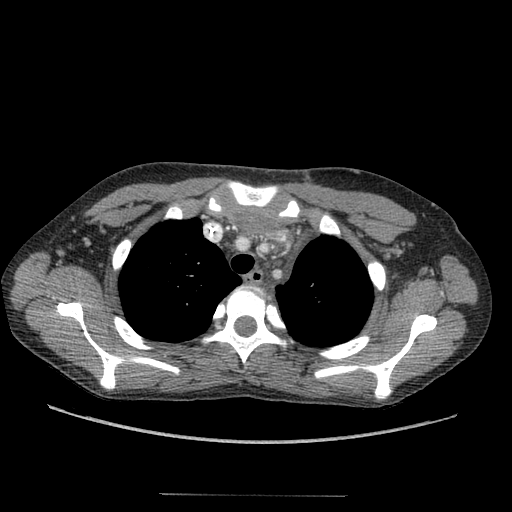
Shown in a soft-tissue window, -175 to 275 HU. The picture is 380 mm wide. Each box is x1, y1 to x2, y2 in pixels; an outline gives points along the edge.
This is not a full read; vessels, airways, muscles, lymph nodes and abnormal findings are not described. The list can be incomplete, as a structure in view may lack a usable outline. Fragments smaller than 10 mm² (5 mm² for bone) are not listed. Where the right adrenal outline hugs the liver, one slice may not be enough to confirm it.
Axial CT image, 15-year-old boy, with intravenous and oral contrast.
Anatomy:
Spinal canal: x1=235 y1=315 x2=255 y2=336
Right lung: outline [193, 218, 201, 223, 202, 236, 221, 251, 227, 268, 240, 278, 240, 283, 217, 303, 205, 330, 194, 337, 182, 341, 145, 337, 128, 322, 124, 312, 119, 287, 124, 265, 136, 243, 155, 226, 169, 220]
Left lung: outline [321, 236, 343, 241, 357, 255, 371, 283, 373, 299, 365, 321, 352, 337, 332, 345, 308, 345, 289, 332, 276, 289, 290, 279, 300, 253]
Esophagus: x1=242 y1=270 x2=263 y2=284
Skeleton: outline [72, 302, 78, 302, 81, 304, 83, 322, 86, 327, 86, 331, 92, 340, 104, 351, 111, 355, 122, 358, 124, 360, 118, 363, 114, 368, 113, 375, 115, 384, 113, 387, 108, 388, 101, 384, 100, 380, 103, 376, 104, 369, 101, 356, 84, 335, 84, 330, 80, 323, 71, 316, 60, 315, 57, 311, 57, 306, 59, 303]; x1=113 y1=240 x2=130 y2=268; outline [116, 317, 122, 319, 141, 338, 142, 343, 148, 348, 140, 349, 126, 342, 115, 327, 114, 319]; outline [134, 357, 151, 358, 163, 362, 177, 368, 178, 372, 176, 373, 149, 364, 131, 361, 130, 359]; x1=166 y1=206 x2=182 y2=218; outline [239, 288, 250, 291, 262, 299, 266, 307, 271, 305, 275, 308, 284, 326, 275, 326, 269, 320, 266, 313, 264, 314, 263, 322, 271, 333, 285, 342, 284, 347, 279, 343, 261, 343, 249, 353, 244, 362, 231, 344, 217, 340, 205, 340, 205, 338, 211, 337, 225, 327, 228, 315, 224, 312, 221, 317, 215, 318, 214, 314, 219, 305, 222, 304, 225, 307, 227, 305, 229, 298] with a hole [241, 315, 250, 315, 256, 321, 257, 330, 249, 337, 239, 336, 234, 331, 233, 324]; x1=209 y1=198 x2=220 y2=211; x1=229 y1=182 x2=276 y2=206; outline [292, 200, 296, 203, 299, 209, 297, 215, 294, 217, 281, 216, 279, 214, 280, 212, 283, 211, 287, 207, 288, 203]; outline [422, 314, 434, 317, 436, 319, 435, 327, 432, 330, 418, 334, 413, 340, 410, 348, 393, 367, 388, 381, 390, 391, 387, 395, 383, 397, 378, 397, 376, 395, 375, 389, 378, 379, 372, 371, 362, 367, 358, 367, 348, 372, 316, 377, 315, 373, 317, 371, 329, 367, 340, 365, 377, 365, 387, 361, 399, 352, 407, 343, 413, 321, 416, 316]; x1=320 y1=215 x2=339 y2=233; outline [362, 336, 366, 336, 368, 338, 368, 341, 360, 350, 351, 355, 339, 359, 332, 359, 322, 355, 322, 352]; x1=368 y1=262 x2=385 y2=289
Outer skin contour: outline [153, 162, 282, 170, 352, 168, 383, 176, 410, 189, 451, 217, 483, 266, 491, 294, 491, 314, 483, 337, 469, 355, 425, 388, 399, 403, 375, 409, 304, 405, 254, 397, 173, 403, 115, 401, 93, 395, 44, 363, 17, 339, 2, 297, 1, 276, 31, 236, 89, 189, 121, 170]